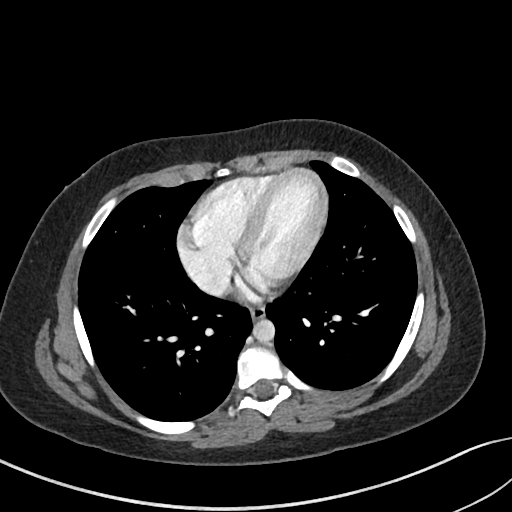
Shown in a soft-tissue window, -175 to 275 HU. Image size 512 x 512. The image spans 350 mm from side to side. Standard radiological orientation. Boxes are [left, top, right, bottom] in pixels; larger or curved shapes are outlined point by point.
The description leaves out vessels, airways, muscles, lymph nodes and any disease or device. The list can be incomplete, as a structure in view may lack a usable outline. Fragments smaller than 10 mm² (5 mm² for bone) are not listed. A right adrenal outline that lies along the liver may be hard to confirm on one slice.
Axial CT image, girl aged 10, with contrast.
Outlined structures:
[{"structure": "vertebral canal", "location": ["outline 260,380 268,380 273,385 273,394 268,398 260,398 256,396 254,393 254,385"]},
{"structure": "right lung", "location": ["outline 199,180 206,180 209,184 191,204 175,232 179,263 189,280 204,294 245,308 251,329 237,354 235,376 223,400 198,417 164,421 135,409 102,374 82,320 78,279 90,243 123,200 143,188 175,188 with a hole 126,303 136,309 138,318 121,308 with a hole 208,325 215,332 209,338 203,334 with a hole 157,335 178,335 180,339 173,344 156,342 with a hole 197,343 202,348 192,352 190,348 with a hole 180,347 184,347 186,353 180,359 182,366 179,368 173,353"], "area": "area 119.6 cm²"},
{"structure": "left lung", "location": ["outline 313,162 324,162 370,188 392,212 415,261 415,298 405,330 391,358 370,379 346,389 325,389 301,379 280,358 274,344 276,326 266,314 269,304 280,300 292,289 328,225 330,194 311,165 with a hole 360,246 365,257 346,264 345,259 350,259 with a hole 378,302 380,304 365,318 355,314 with a hole 333,313 338,313 343,319 324,329 323,323 with a hole 303,317 312,323 308,328 301,322"], "area": "area 95.0 cm²"},
{"structure": "heart", "location": ["outline 298,169 315,172 327,195 323,229 301,266 270,295 254,303 215,296 199,286 184,270 177,246 178,230 196,202 217,185 231,179"], "area": "area 69.7 cm²"},
{"structure": "esophagus", "location": ["[250, 306, 265, 322]"]},
{"structure": "bone", "location": ["outline 75,308 79,313 83,329 85,331 89,343 89,348 93,361 92,364 87,360 84,355 75,332 73,321", "outline 110,200 114,201 113,206 92,238 84,246 83,237 88,225 97,212", "outline 139,418 146,418 158,422 190,422 193,424 193,426 189,430 181,433 163,433 144,425 139,421", "[218, 169, 228, 175]", "outline 250,348 259,348 273,355 277,359 282,376 280,378 276,377 271,379 262,377 249,386 243,389 240,388 238,385 240,379 238,371 238,361 240,356", "outline 283,385 287,386 290,391 290,394 280,401 269,415 266,415 257,409 249,407 239,408 240,402 247,396 258,402 264,402 272,399 278,394 279,388", "[285, 371, 309, 389]", "outline 335,157 342,158 352,164 357,169 358,175 351,175 334,167 331,163", "outline 420,294 423,296 423,309 419,326 412,344 398,366 388,377 381,380 388,366 394,358 400,342 406,332 416,300", "outline 395,206 399,207 407,216 415,234 415,239 413,241 407,236 400,225 394,213"]},
{"structure": "body surface (skin)", "location": ["outline 298,118 343,124 386,146 424,181 459,233 479,288 485,344 472,384 452,407 429,423 392,439 309,459 256,467 181,467 126,459 81,445 35,425 1,397 1,300 36,225 66,186 103,157 131,144 157,138 227,132"]}]